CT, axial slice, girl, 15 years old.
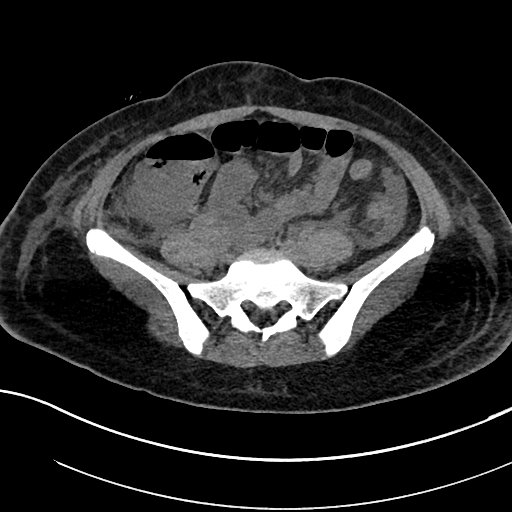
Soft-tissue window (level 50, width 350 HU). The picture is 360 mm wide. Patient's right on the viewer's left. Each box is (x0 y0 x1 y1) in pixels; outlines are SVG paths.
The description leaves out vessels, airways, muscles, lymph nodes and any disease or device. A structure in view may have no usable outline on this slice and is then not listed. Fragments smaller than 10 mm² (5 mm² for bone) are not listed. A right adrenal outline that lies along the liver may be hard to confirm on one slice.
Anatomy:
- Large intestine: outline M181 131L202 133L219 155V163L193 203L173 212L150 211L141 205L136 195L134 168L151 144Z; (348 158 373 180); (366 191 388 219)
- Small intestine: outline M241 119L346 129L354 134L355 142L339 187L323 213L311 215L304 212L287 219L264 243L242 251L227 264L220 262L212 249L190 236L183 215L198 200L203 203L208 198L218 171L233 159L216 148L209 136L210 130L217 124Z with a hole M247 149L288 156L291 160L288 174L291 176L299 171L303 149L316 151L321 158L309 181L285 196L275 198L270 188L261 186L257 195L266 206L254 217L240 202L259 177L244 153Z; (257 155 275 170)
- Bones: outline M93 229L103 231L134 257L177 284L189 306L207 331V336L201 344L199 353H194L185 346L179 334L176 317L168 300L148 278L125 263L90 250L86 242V236Z; outline M256 251L277 253L307 278L328 284H343L346 291L329 299L309 319L297 315L293 327L277 331L265 340L261 330L243 331L232 323L229 315H219L203 299L193 296L188 286L221 280L240 256Z with a hole M249 300L261 309H271L283 300L291 309L274 324L259 328L241 307L243 301Z; outline M424 227L433 235L430 248L404 262L371 290L355 315L346 342L336 352L327 353L326 345L320 333L343 303L352 286L392 256Z
- Skin surface: outline M233 60L270 64L302 78L332 76L375 88L418 116L473 169L510 216V347L484 367L456 381L408 397L331 413H249L197 407L123 387L1 329V219L46 159L75 134L101 118L145 98L161 96L195 70Z